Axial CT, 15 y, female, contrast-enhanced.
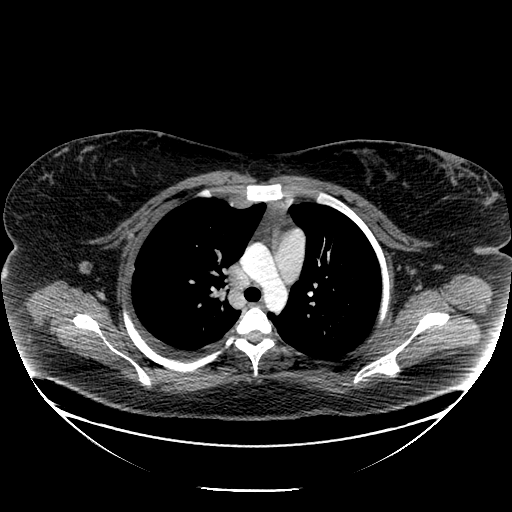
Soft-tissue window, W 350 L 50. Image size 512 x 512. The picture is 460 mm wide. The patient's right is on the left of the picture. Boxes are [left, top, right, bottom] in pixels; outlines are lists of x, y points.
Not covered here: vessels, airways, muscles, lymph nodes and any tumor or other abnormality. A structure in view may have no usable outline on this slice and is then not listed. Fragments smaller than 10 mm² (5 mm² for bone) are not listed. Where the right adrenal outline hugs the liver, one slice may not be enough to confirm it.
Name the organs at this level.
Spinal canal, right lung, left lung, right breast and left breast.
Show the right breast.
Outline 127,130 151,130 218,149 225,154 228,165 205,169 166,185 111,227 92,237 30,246 17,246 11,242 4,226 5,201 11,186 26,168 65,142.
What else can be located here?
Spinal canal: [247, 330, 261, 342]
Right lung: outline 197,198 222,200 237,210 257,204 265,207 241,255 234,262 226,267 221,265 222,252 214,249 223,285 211,285 208,296 220,302 221,310 227,302 239,312 237,319 215,341 185,349 159,339 143,325 133,304 132,285 135,262 149,234 169,212 with a hole 210,269 221,275 213,276 208,272
Left lung: outline 299,204 327,206 350,219 371,246 379,268 379,301 370,330 355,347 337,357 313,357 299,351 281,337 270,317 277,316 287,306 291,289 301,278 305,264 307,235 291,214 291,207 with a hole 323,235 327,242 319,268 316,258 320,254 with a hole 331,243 331,262 327,264 326,250 with a hole 313,281 319,283 315,290 312,287 with a hole 309,289 315,293 311,298 306,295 with a hole 313,299 317,303 313,308 308,305
Left breast: outline 354,139 429,146 483,168 502,187 510,225 509,240 497,249 470,252 429,239 398,223 361,193 314,174 300,164 301,155 309,148
Bones: outline 79,314 85,314 92,318 98,324 98,328 103,338 93,330 78,327 72,320; outline 107,342 114,349 133,361 149,378 150,383 143,383 139,378 136,367 128,359 113,351 107,345; outline 125,314 146,345 152,351 163,358 178,363 188,364 206,358 213,354 215,354 215,357 201,366 189,371 176,370 156,362 147,356 132,340 126,327; [201, 191, 209, 196]; [227, 338, 232, 344]; outline 238,338 245,339 253,346 260,343 265,338 272,340 274,343 272,347 267,349 260,356 257,363 257,369 255,374 251,359 244,351 237,347 235,344; [237, 308, 271, 334]; [247, 184, 282, 200]; outline 321,194 331,196 349,208 365,224 380,247 384,257 389,284 388,302 383,317 381,316 384,300 383,268 375,248 364,231 349,216 339,209 326,203 323,203 322,199 319,199; outline 432,312 447,314 449,316 448,320 446,323 442,325 430,326 410,339 408,343 395,357 395,362 398,366 398,371 392,375 383,372 375,372 356,382 354,381 355,377 365,367 384,357 408,340 412,336 419,321 427,313
Skin surface: outline 131,129 156,130 236,152 280,153 342,140 392,140 444,150 487,170 502,188 510,219 511,238 506,249 511,254 511,279 498,339 482,372 433,423 420,422 387,433 318,445 283,448 188,445 121,433 65,417 27,371 9,323 0,280 2,263 11,249 2,223 4,201 21,173 56,146 85,136